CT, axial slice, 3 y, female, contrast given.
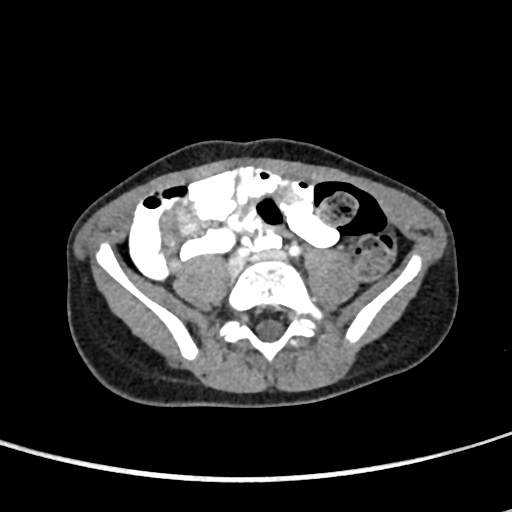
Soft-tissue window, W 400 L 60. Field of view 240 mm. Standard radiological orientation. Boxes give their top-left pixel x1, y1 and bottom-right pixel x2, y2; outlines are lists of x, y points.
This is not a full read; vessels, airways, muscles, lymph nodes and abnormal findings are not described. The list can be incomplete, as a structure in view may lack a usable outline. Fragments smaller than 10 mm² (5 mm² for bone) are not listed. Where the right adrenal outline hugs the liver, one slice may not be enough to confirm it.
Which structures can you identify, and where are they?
Small intestine: outline [239, 166, 256, 166, 290, 180, 310, 182, 311, 213, 338, 233, 337, 240, 325, 248, 307, 242, 289, 226, 278, 202, 266, 194, 254, 203, 254, 213, 273, 234, 281, 237, 280, 248, 253, 253, 248, 245, 241, 245, 228, 253, 196, 255, 164, 282, 145, 276, 130, 257, 128, 247, 134, 211, 140, 200, 153, 190] with a hole [209, 219, 220, 220, 225, 226, 222, 229, 211, 227, 199, 238, 186, 239, 200, 223]. The large intestine is at outline [265, 196, 271, 197, 285, 216, 285, 223, 292, 232, 294, 237, 293, 239, 273, 232, 257, 215, 255, 205]; outline [326, 180, 348, 181, 371, 193, 390, 220, 395, 234, 396, 253, 388, 270, 379, 278, 361, 281, 353, 267, 353, 255, 349, 251, 332, 247, 340, 239, 340, 233, 313, 213, 313, 186, 316, 182]. Skeleton: outline [103, 243, 106, 243, 110, 247, 118, 265, 130, 282, 146, 297, 173, 314, 182, 323, 198, 351, 193, 359, 188, 359, 182, 355, 177, 342, 164, 322, 139, 298, 125, 288, 100, 265, 96, 258, 96, 254]; outline [295, 319, 299, 321, 301, 319, 307, 319, 312, 322, 314, 325, 314, 327, 312, 328, 313, 334, 310, 336, 292, 335, 270, 360, 255, 347, 248, 338, 240, 338, 234, 342, 231, 342, 227, 341, 225, 337, 220, 334, 220, 330, 225, 324, 230, 321, 236, 321, 240, 326, 246, 326, 260, 341, 272, 343, 276, 342, 285, 333, 290, 324]; outline [274, 260, 279, 260, 290, 266, 298, 274, 310, 301, 321, 314, 319, 318, 309, 312, 299, 314, 294, 309, 280, 303, 257, 304, 244, 310, 238, 310, 232, 306, 229, 301, 230, 294, 244, 272, 255, 263]; outline [414, 255, 420, 258, 420, 268, 418, 272, 379, 309, 359, 338, 356, 341, 351, 342, 346, 337, 346, 333, 356, 316, 365, 306, 394, 282]. Outer skin contour at outline [267, 138, 297, 140, 328, 149, 414, 189, 440, 208, 454, 239, 459, 287, 457, 307, 448, 332, 440, 344, 415, 366, 313, 403, 257, 409, 162, 408, 141, 405, 114, 394, 87, 368, 69, 328, 66, 255, 76, 221, 94, 201, 114, 186, 179, 148, 211, 140].